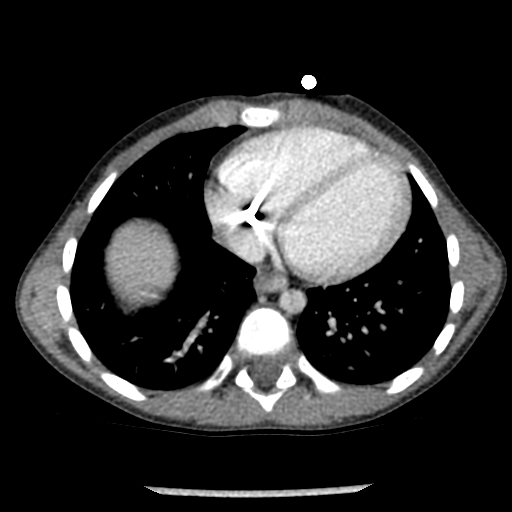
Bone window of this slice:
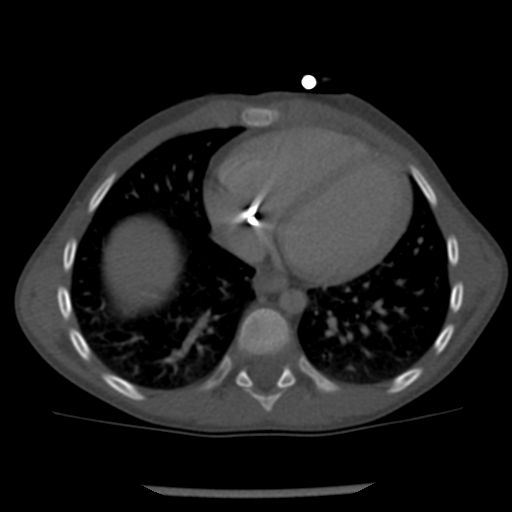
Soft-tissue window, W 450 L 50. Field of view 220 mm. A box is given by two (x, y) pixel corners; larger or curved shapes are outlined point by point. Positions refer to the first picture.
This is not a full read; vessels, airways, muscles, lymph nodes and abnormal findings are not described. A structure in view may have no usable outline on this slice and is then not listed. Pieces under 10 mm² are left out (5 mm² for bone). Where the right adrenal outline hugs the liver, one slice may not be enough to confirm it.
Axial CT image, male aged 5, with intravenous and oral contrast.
Outlined structures:
| Structure | Location |
|---|---|
| Right lung | outline (232, 124) (242, 126) (244, 131) (213, 168) (205, 202) (215, 240) (255, 268) (257, 298) (244, 316) (232, 347) (209, 376) (176, 391) (141, 388) (107, 369) (93, 354) (78, 328) (69, 291) (78, 240) (90, 216) (118, 176) (147, 150) (177, 132) with a hole (136, 223) (150, 224) (160, 230) (174, 252) (170, 282) (154, 299) (144, 302) (124, 299) (115, 288) (108, 268) (108, 253) (115, 236) (124, 227) |
| Liver | outline (136, 221) (157, 225) (169, 236) (177, 251) (173, 274) (162, 294) (155, 300) (140, 304) (122, 299) (115, 292) (108, 273) (108, 256) (115, 235) (127, 223) |
| Heart | outline (296, 128) (323, 128) (363, 140) (389, 156) (405, 174) (409, 210) (403, 227) (375, 261) (352, 277) (332, 283) (316, 283) (286, 269) (246, 261) (223, 247) (214, 235) (206, 193) (210, 178) (222, 159) (246, 140) |
| Spinal canal | (252, 360)-(280, 387) |
| Esophagus | (261, 271)-(283, 291) |
| Left lung | outline (414, 185) (428, 202) (445, 241) (450, 292) (443, 325) (428, 350) (393, 377) (374, 383) (354, 383) (333, 377) (309, 361) (297, 338) (298, 321) (308, 303) (307, 293) (312, 288) (347, 282) (382, 260) (406, 229) (412, 212) |
| Bones | (56, 286)-(71, 321); (62, 238)-(76, 271); (69, 328)-(90, 361); outline (112, 173) (115, 173) (113, 181) (99, 203) (91, 212) (89, 212) (88, 205) (91, 197) (100, 185); (102, 373)-(144, 400); (201, 356)-(231, 389); outline (285, 366) (289, 367) (295, 378) (295, 381) (292, 385) (282, 391) (281, 395) (274, 402) (269, 411) (267, 411) (254, 397) (236, 383) (236, 378) (238, 374) (244, 369) (252, 382) (251, 390) (254, 393) (264, 396) (275, 394) (282, 390) (276, 385) (276, 383); (238, 308)-(289, 353); (242, 108)-(279, 126); outline (302, 356) (313, 369) (336, 385) (338, 389) (333, 392) (325, 392) (320, 390) (317, 387) (314, 380) (301, 370) (298, 363) (299, 359); (388, 368)-(422, 393); outline (411, 164) (420, 171) (434, 191) (437, 199) (435, 206) (432, 205) (429, 201) (412, 174) (409, 167); (434, 324)-(454, 353); (447, 235)-(459, 266); (450, 281)-(463, 312) |
| Skin surface | outline (298, 88) (310, 95) (324, 91) (357, 98) (398, 125) (425, 151) (505, 257) (510, 269) (507, 286) (485, 326) (457, 364) (430, 388) (381, 417) (317, 431) (200, 431) (161, 425) (115, 407) (55, 369) (26, 335) (17, 314) (16, 291) (28, 261) (101, 157) (137, 126) (183, 102) (211, 95) (261, 94) |